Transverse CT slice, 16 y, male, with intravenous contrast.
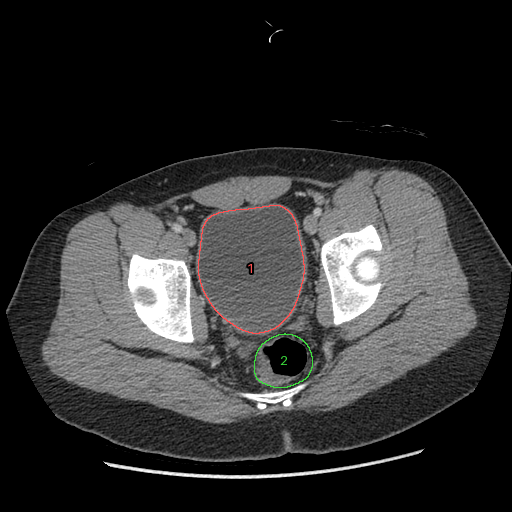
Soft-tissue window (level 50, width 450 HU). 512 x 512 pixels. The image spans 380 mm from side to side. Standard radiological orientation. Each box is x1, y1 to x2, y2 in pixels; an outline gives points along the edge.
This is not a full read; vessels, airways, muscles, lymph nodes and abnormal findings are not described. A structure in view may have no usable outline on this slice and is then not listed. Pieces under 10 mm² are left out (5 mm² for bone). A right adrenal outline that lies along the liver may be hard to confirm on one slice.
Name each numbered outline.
1: urinary bladder
2: rectum
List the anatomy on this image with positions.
- Urinary bladder: outline [269, 205, 280, 205, 292, 214, 297, 225, 304, 273, 289, 315, 273, 329, 252, 333, 223, 318, 206, 297, 198, 275, 201, 233, 205, 221, 213, 214]; 61.1 cm²
- Rectum: outline [284, 333, 295, 335, 307, 344, 312, 356, 312, 367, 308, 376, 302, 381, 287, 387, 273, 387, 262, 383, 256, 378, 254, 373, 255, 355, 262, 343, 273, 336]; 14.2 cm²
- Left femoral head: x1=355 y1=257 x2=378 y2=281; 2.6 cm²
- Other bones: outline [135, 254, 147, 259, 169, 259, 182, 261, 185, 264, 190, 277, 189, 311, 193, 336, 190, 342, 176, 341, 157, 334, 137, 315, 134, 307, 136, 303, 151, 307, 157, 302, 157, 298, 155, 292, 144, 285, 138, 286, 133, 291, 130, 290, 127, 279, 130, 261]; outline [302, 385, 303, 386, 300, 389, 288, 398, 290, 404, 287, 406, 283, 404, 283, 400, 272, 403, 258, 401, 256, 399, 244, 395, 282, 392]; x1=258 y1=404 x2=265 y2=409; outline [369, 225, 375, 229, 381, 242, 381, 248, 361, 251, 347, 267, 355, 281, 365, 286, 378, 283, 381, 285, 380, 289, 375, 301, 365, 311, 350, 320, 336, 324, 333, 319, 330, 286, 322, 265, 321, 249, 331, 239, 343, 233, 359, 231]
- Skin surface: outline [255, 148, 310, 148, 386, 160, 424, 162, 441, 169, 460, 186, 511, 263, 510, 292, 499, 332, 474, 387, 463, 399, 433, 418, 373, 445, 323, 455, 290, 454, 224, 466, 142, 453, 63, 421, 32, 379, 8, 317, 8, 307, 24, 265, 42, 230, 69, 208, 154, 170, 192, 158]